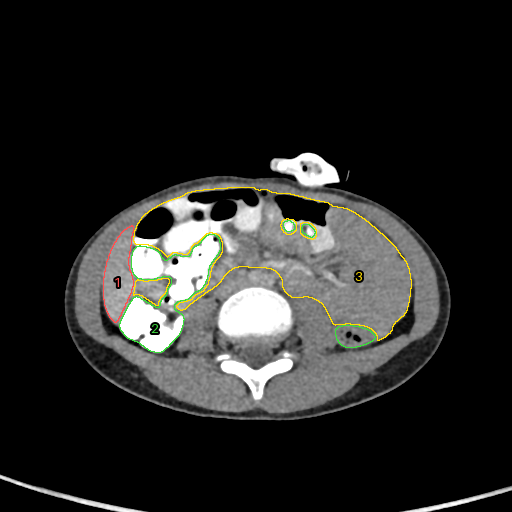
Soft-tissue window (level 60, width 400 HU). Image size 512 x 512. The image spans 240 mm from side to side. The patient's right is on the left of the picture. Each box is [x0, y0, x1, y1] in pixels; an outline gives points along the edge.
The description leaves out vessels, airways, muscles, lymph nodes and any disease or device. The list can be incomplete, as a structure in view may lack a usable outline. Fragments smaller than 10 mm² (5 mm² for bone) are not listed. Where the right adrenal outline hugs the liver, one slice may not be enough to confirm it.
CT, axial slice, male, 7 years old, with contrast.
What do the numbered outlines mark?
1: liver
2: large intestine
3: small intestine
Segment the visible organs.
The liver is at [103, 225, 133, 322]. Large intestine at outline 208,234 219,238 220,250 209,266 203,287 174,305 184,318 179,335 161,352 150,351 127,338 120,330 119,323 132,298 140,297 158,307 171,283 168,276 137,278 131,268 133,249 139,245 153,248 165,260 174,254 188,256 192,248; [283, 220, 294, 231]; [301, 224, 315, 237]; [335, 325, 375, 347]. Small intestine at outline 227,187 254,187 328,202 355,212 382,233 406,261 411,279 407,310 395,322 390,333 377,340 376,334 366,326 333,324 320,302 307,296 291,297 284,291 279,275 265,267 235,267 185,309 178,309 176,305 179,302 191,299 208,283 211,267 222,251 221,239 210,232 187,254 173,252 167,257 151,245 134,243 136,225 145,213 163,202 195,190 with a hole 287,218 296,223 296,229 290,234 284,232 280,225 with a hole 303,222 315,228 314,238 300,232; [133, 278, 169, 305]. The bones are at outline 285,353 289,354 288,357 292,361 291,367 286,371 276,373 271,376 263,385 262,394 259,399 254,398 250,387 242,378 234,373 225,372 221,368 223,360 219,360 217,358 221,355 226,354 229,356 229,360 243,363 253,370 258,370 269,363 283,358; outline 258,287 270,290 285,300 290,310 290,323 287,328 269,334 249,333 235,336 225,333 219,326 220,311 224,303 241,290. Skin surface at outline 258,177 351,190 390,210 423,238 438,259 449,289 447,324 431,357 410,378 378,397 332,413 293,420 223,419 184,413 142,399 103,377 80,353 70,334 65,314 68,276 86,242 119,212 171,186 210,178 248,180.